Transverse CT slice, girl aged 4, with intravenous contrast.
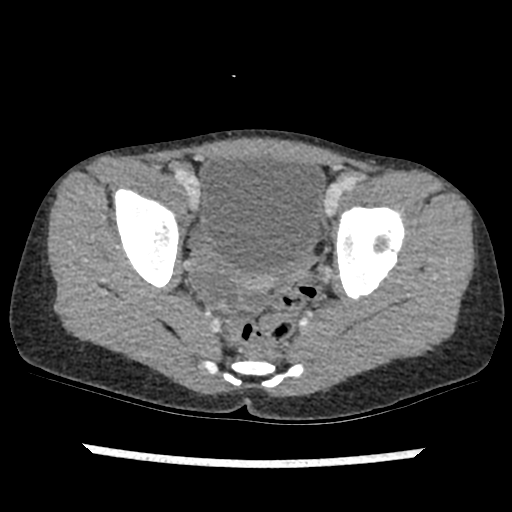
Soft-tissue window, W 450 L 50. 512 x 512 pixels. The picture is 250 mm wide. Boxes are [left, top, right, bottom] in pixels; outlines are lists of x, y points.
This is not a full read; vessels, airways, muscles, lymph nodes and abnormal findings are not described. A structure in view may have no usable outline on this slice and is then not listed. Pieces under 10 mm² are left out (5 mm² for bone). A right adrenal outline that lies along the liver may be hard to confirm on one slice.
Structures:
- Small intestine: outline 196,223 199,224 207,252 220,267 228,272 237,286 250,292 273,291 272,303 261,316 239,318 224,327 200,301 187,274 187,239 190,229
- Large intestine: outline 315,244 324,249 324,254 316,269 322,288 300,312 297,328 291,335 281,339 271,338 263,332 261,323 264,316 276,305 278,282 310,254
- Urinary bladder: outline 238,154 269,154 309,161 316,163 324,174 325,186 315,241 308,254 286,273 270,277 236,273 219,263 206,245 201,225 201,165 214,156
- Rectum: [225, 319, 289, 362]
- Uterus and cervix: [234, 274, 278, 290]
- Skeleton: outline 119,189 130,190 153,200 174,215 178,231 176,257 171,277 161,287 146,281 135,270 126,255 115,213 115,193; [205, 362, 216, 373]; [223, 373, 241, 385]; [232, 361, 274, 374]; outline 297,364 300,364 303,369 298,376 285,376 279,383 272,387 262,385 262,382 270,380 277,375 285,374 293,366; outline 354,207 387,207 399,214 404,229 394,265 376,288 355,299 346,293 339,277 336,245 342,214
- Outer skin contour: outline 246,129 306,134 364,152 408,160 435,172 470,201 487,230 503,297 502,320 495,343 485,364 476,373 373,411 334,419 292,422 240,412 204,413 155,405 48,373 23,356 10,321 11,295 30,228 54,183 76,164 109,150